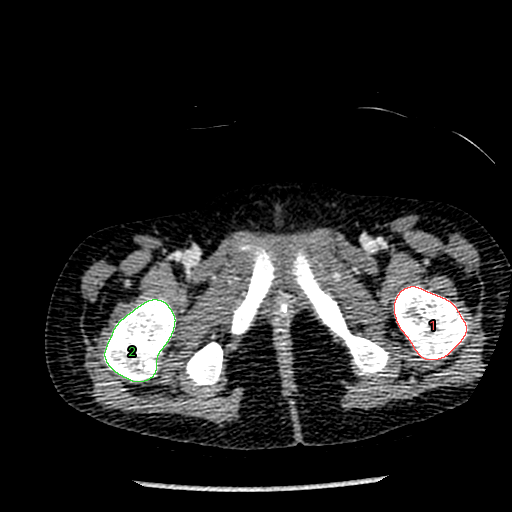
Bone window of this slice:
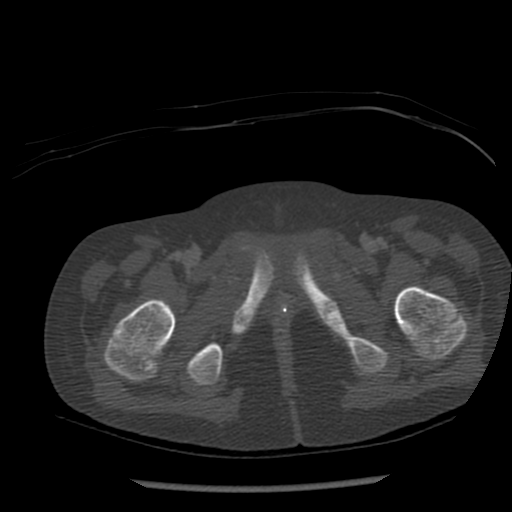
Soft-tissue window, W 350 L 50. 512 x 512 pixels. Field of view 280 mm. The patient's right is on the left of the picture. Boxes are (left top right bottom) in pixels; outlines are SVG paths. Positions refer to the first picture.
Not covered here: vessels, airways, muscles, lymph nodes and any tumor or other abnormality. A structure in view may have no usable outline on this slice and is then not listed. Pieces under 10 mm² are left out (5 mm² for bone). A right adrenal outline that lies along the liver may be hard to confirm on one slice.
Axial CT image, female aged 9.
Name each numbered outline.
1: upper left femur
2: upper right femur
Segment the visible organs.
- Upper right femur: outline M152 299L161 300L168 305L174 315V327L171 336L157 356L153 376L144 381H132L118 374L108 365L104 352L118 322L135 308Z
- Upper left femur: outline M410 286L421 288L450 301L465 322V335L444 357L438 359L421 357L396 321L395 299L401 290Z
- Remaining bones: (157 358 162 365); outline M212 342L218 344L222 350L221 369L218 378L211 384H196L197 383L189 376L190 375L187 372L188 362L197 352Z; outline M260 254H266L268 256V259L273 267V277L270 281L271 283L266 293L256 308L246 329L241 333H234L232 331L234 312L241 305L247 295L256 260Z; outline M298 256H302L306 260L318 287L336 303L348 331L353 336L373 342L387 352V359L382 370L362 372V369L354 361L346 341L319 316L314 305L298 282V276L295 273L297 269L295 262Z
- Body surface (skin): outline M287 181L314 182L355 194L450 204L475 218L510 258V298L499 332L481 376L463 402L426 421L355 443L270 451H228L165 441L110 427L73 408L61 397L46 364V316L60 272L84 239L109 226L193 209L230 190Z